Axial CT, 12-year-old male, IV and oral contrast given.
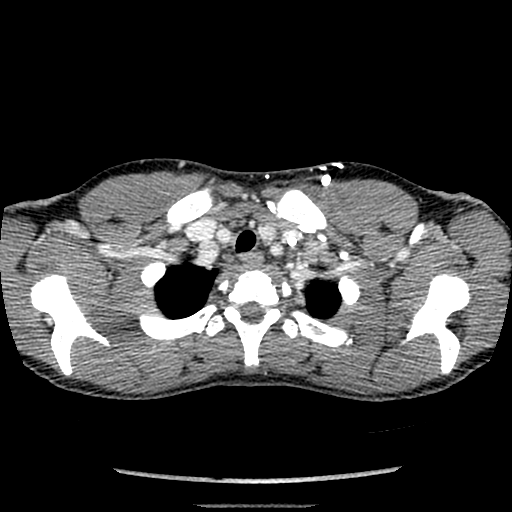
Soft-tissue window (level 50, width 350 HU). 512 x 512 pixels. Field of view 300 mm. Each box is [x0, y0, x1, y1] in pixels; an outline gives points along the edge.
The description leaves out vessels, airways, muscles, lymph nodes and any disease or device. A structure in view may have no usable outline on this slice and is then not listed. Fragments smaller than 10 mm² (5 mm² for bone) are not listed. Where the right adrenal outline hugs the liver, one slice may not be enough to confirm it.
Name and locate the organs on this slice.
Vertebral canal at [241, 302, 262, 323]. The right lung is at [156, 266, 213, 317]. Left lung: [307, 283, 339, 317]. Esophagus at [241, 251, 263, 268]. Bone: outline 55,275 62,276 65,279 71,297 85,321 106,340 106,343 101,343 92,337 78,335 70,346 71,371 68,374 60,368 51,346 55,322 45,311 37,309 32,304 31,299 33,287 38,282; outline 207,306 212,306 214,308 212,314 215,317 220,317 223,323 223,326 212,335 208,334 204,329 199,332 191,331 179,337 170,339 157,339 146,333 141,325 141,318 145,314 154,314 168,320 178,320 191,316; [142, 264, 165, 285]; [168, 192, 210, 223]; [221, 282, 227, 289]; outline 253,270 267,275 275,288 277,301 270,307 277,309 279,316 269,326 259,342 257,362 248,365 244,361 244,347 238,331 224,316 224,312 229,306 233,306 245,324 256,325 262,321 268,309 267,307 255,300 233,303 229,298 239,277; [278, 190, 325, 233]; [282, 283, 289, 294]; outline 297,312 302,313 331,328 340,330 345,335 345,339 340,344 331,346 315,341 303,335 299,331 294,336 290,336 284,330 283,326 287,320 295,322 296,319 294,315; [338, 277, 359, 303]; outline 440,275 461,279 467,285 469,295 467,303 460,309 453,311 444,322 444,326 456,337 459,343 456,359 447,372 441,369 442,357 439,341 434,333 427,332 412,338 407,337 416,314 426,301 430,283. Body surface (skin): outline 147,158 191,160 236,171 281,170 336,161 360,162 389,170 428,188 469,194 481,200 510,226 511,239 510,299 489,357 472,373 446,389 421,397 390,401 352,400 277,386 220,386 158,399 118,400 75,393 43,379 24,362 1,299 1,214 18,202 71,190 117,164.